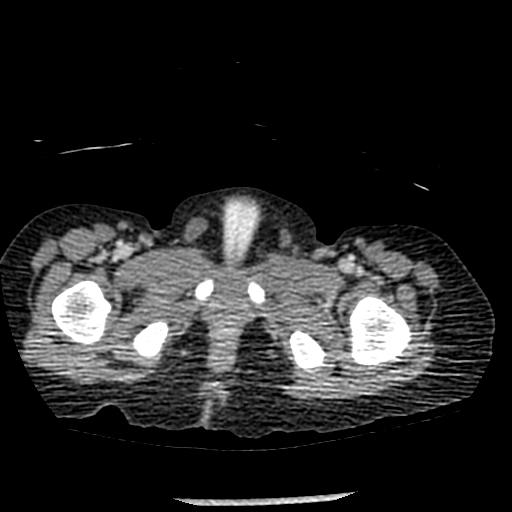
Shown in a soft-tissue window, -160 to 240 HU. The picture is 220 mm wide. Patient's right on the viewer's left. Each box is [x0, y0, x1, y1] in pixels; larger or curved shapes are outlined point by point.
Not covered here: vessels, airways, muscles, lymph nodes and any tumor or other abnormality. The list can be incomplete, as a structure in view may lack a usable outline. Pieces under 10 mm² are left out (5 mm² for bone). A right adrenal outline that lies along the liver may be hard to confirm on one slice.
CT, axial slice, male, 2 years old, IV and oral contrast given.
On this slice:
The right proximal femur is at outline 86,280 94,282 99,287 105,300 111,306 105,318 101,338 96,343 84,343 68,335 58,325 51,308 53,299 60,292. The left proximal femur is at outline 364,297 379,299 398,314 410,330 409,341 396,356 374,365 362,365 356,362 352,356 350,317 354,308. The other bones are at [133, 321, 167, 357]; [196, 280, 211, 299]; [248, 282, 263, 303]; [290, 331, 325, 368]. Skin surface at outline 232,187 256,188 291,202 326,236 335,236 359,226 401,224 423,228 442,239 477,281 493,315 491,350 472,389 454,403 423,413 337,432 281,433 259,438 208,430 146,428 113,411 72,418 52,408 22,359 1,303 1,250 29,221 57,206 96,204 126,210 158,222 192,196.